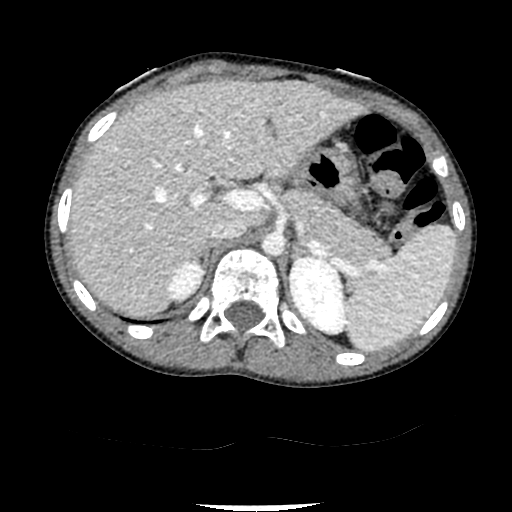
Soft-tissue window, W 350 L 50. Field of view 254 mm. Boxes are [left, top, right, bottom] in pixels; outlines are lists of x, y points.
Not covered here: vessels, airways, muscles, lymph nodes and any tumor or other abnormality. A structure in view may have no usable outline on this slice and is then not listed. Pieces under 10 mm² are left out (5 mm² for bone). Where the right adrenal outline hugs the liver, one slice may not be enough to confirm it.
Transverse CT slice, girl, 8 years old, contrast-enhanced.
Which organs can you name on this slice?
Liver, right kidney, right adrenal gland, spinal canal, pancreas, left kidney, stomach, spleen, large intestine and small intestine.
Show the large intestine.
Outline 374,112 383,114 404,134 419,141 446,206 441,220 420,228 396,248 391,245 388,233 404,210 396,200 381,197 370,187 366,163 352,140 351,129 357,118; 16.8 cm².
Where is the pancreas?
Outline 291,189 301,189 315,194 378,235 391,248 391,256 351,264 330,253 316,240 305,237 302,222 280,198 284,191; 9.9 cm².
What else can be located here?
Liver: outline 280,79 315,84 369,109 316,142 284,178 237,180 225,185 220,192 220,200 225,207 244,212 264,210 267,219 262,225 251,226 240,236 214,241 176,265 163,283 163,294 170,303 168,309 148,317 132,317 101,303 76,271 69,235 76,184 92,147 123,114 158,92 196,82; 93.4 cm²
Right kidney: [165, 261, 205, 303]; 2.9 cm²
Right adrenal gland: [194, 249, 210, 268]
Spinal canal: [225, 299, 264, 329]
Left kidney: outline 308,256 328,262 339,274 345,315 345,325 340,333 327,334 313,326 303,317 292,299 289,288 290,268 296,259; 8.3 cm²
Stomach: outline 317,146 337,148 350,160 360,188 361,197 356,204 342,206 308,187 297,186 290,182 290,177 296,167; 7.0 cm²
Spleen: outline 435,224 449,226 456,242 451,270 439,302 428,317 398,343 373,352 359,350 346,334 346,281 371,273 419,231; 21.9 cm²
Small intestine: [370, 200, 400, 227]; 1.6 cm²
Bones: [57, 189, 71, 231]; [74, 281, 95, 310]; [88, 112, 115, 141]; [128, 325, 152, 339]; [189, 297, 209, 320]; outline 235,250 256,252 273,266 277,279 275,289 277,320 284,339 282,346 266,335 250,331 266,315 264,309 252,299 231,301 224,309 224,317 233,326 232,330 219,331 206,341 201,339 204,324 213,310 212,287 216,270 221,260; [282, 310, 304, 333]; [336, 352, 364, 365]; [420, 302, 446, 333]; [433, 157, 447, 175]; [452, 202, 464, 229]
Skin surface: outline 205,52 251,54 360,74 410,101 439,131 471,193 476,224 475,256 467,291 455,317 438,340 420,356 377,377 326,387 290,387 235,375 169,375 138,365 115,352 88,331 70,311 48,266 44,225 52,184 72,136 99,104 130,80 158,66